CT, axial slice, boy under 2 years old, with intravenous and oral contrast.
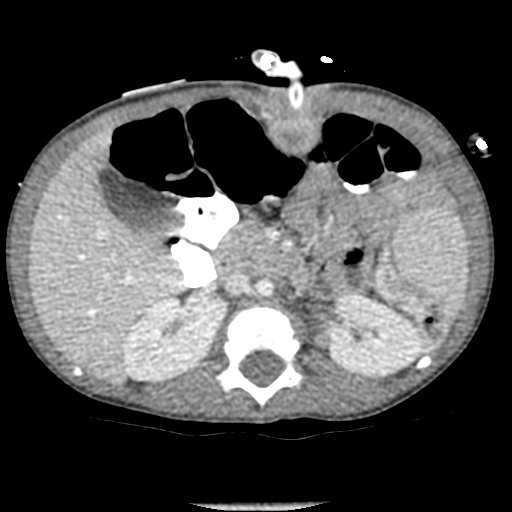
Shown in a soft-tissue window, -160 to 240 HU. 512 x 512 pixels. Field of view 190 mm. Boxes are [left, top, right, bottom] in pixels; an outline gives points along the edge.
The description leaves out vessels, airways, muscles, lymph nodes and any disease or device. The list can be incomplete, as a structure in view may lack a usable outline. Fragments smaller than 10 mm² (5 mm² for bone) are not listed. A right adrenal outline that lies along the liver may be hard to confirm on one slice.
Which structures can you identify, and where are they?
[{"structure": "liver", "location": ["outline 84,140 89,144 93,168 110,215 124,226 156,236 175,260 185,284 182,291 161,295 146,304 129,324 120,352 126,381 120,386 98,379 55,347 36,313 28,278 28,243 38,204 62,162"]},
{"structure": "gallbladder", "location": ["outline 104,166 111,167 122,177 165,198 175,210 177,216 176,227 166,231 147,229 132,225 113,215 106,204 100,176 100,171"]},
{"structure": "large intestine", "location": ["outline 221,95 237,99 252,113 278,149 299,153 308,162 305,176 282,202 267,208 247,208 221,191 209,197 187,199 166,195 129,179 108,163 108,133 114,125 154,114 167,106 184,106", "outline 388,238 390,241 390,261 394,270 409,286 434,297 443,313 448,333 441,343 428,353 424,352 422,334 416,321 405,311 379,297 375,291 374,281 378,256"]},
{"structure": "right kidney", "location": ["outline 206,293 220,297 226,310 203,358 192,368 168,379 141,380 130,376 124,364 124,345 139,315 160,298 174,296 184,306"]},
{"structure": "small intestine", "location": ["outline 335,109 355,110 378,118 417,142 437,165 456,209 429,204 396,221 377,245 367,294 344,291 329,299 316,297 317,255 309,248 292,249 282,245 251,218 240,219 232,225 211,252 217,278 201,287 190,288 166,240 166,236 176,232 181,225 177,201 214,198 221,194 244,210 277,209 297,192 313,167 307,150 316,144 323,118"]},
{"structure": "duodenum", "location": ["outline 244,223 253,223 264,236 288,252 307,253 315,258 315,283 309,297 300,294 278,279 243,273 220,263 218,253 224,238 233,228"]},
{"structure": "spinal canal", "location": ["[242, 351, 281, 384]"]},
{"structure": "stomach", "location": ["[270, 116, 317, 149]"]},
{"structure": "left kidney", "location": ["outline 348,294 383,304 414,325 421,337 420,355 399,371 381,378 362,377 340,367 332,359 329,346 319,346 315,338 325,332 327,322 335,317 336,298"]},
{"structure": "spleen", "location": ["outline 427,208 451,210 459,218 466,239 467,288 461,309 452,325 447,320 442,300 407,280 398,271 393,259 394,230 404,219"]},
{"structure": "skeleton", "location": ["outline 256,306 271,308 284,315 293,331 292,337 298,342 297,350 289,359 270,348 259,347 252,349 238,362 237,369 241,374 259,388 266,388 288,367 300,376 298,383 281,387 262,404 242,387 225,390 217,378 230,366 230,359 224,349 225,343 229,340 228,326 240,312", "[417, 356, 430, 367]"]},
{"structure": "outer skin contour", "location": ["outline 267,56 286,61 313,80 359,83 397,94 432,114 463,147 483,189 493,231 491,292 473,337 459,356 417,393 377,415 354,421 298,420 254,425 185,422 121,409 79,393 58,378 26,341 1,273 1,267 5,268 1,230 26,171 44,145 62,128 122,94 173,81 242,78"]}]